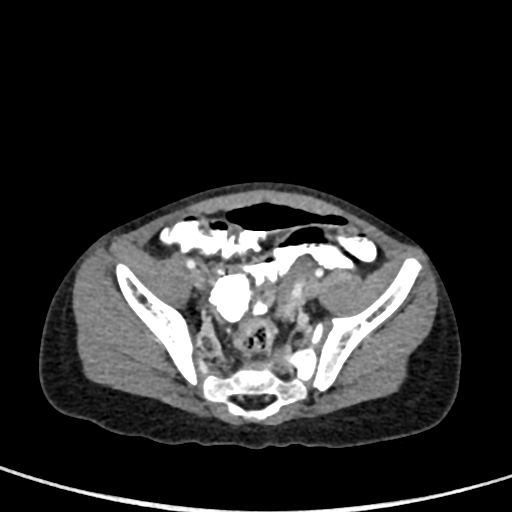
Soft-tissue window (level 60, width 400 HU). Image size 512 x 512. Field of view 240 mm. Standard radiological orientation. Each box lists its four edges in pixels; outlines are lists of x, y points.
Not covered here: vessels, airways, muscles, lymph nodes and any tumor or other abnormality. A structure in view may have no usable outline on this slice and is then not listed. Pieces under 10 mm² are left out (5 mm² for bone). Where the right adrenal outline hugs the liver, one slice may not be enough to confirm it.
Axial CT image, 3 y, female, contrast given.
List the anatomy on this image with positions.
Large intestine: outline (259, 201) (274, 201) (345, 216) (371, 237) (376, 247) (376, 258) (365, 262) (341, 247) (355, 266) (352, 269) (329, 270) (321, 266) (311, 269) (293, 284) (281, 318) (274, 317) (274, 302) (264, 315) (246, 311) (236, 322) (230, 323) (208, 301) (210, 270) (207, 262) (225, 265) (250, 262) (265, 254) (287, 232) (272, 239) (261, 251) (232, 260) (181, 250) (169, 253) (160, 249) (155, 239) (162, 227) (181, 215)
Rectum: left=232, top=314, right=273, bottom=356
Skeleton: outline (119, 264) (126, 266) (150, 292) (183, 318) (192, 346) (191, 360) (196, 377) (194, 384) (182, 374) (166, 347) (124, 297) (116, 273); outline (309, 348) (313, 350) (316, 360) (311, 376) (307, 380) (300, 380) (305, 387) (304, 397) (282, 405) (271, 415) (261, 419) (237, 415) (228, 409) (228, 405) (224, 401) (213, 401) (204, 394) (204, 381) (209, 376) (226, 380) (242, 370) (261, 371) (267, 369) (280, 381) (291, 383) (299, 378) (298, 369) (288, 360) (288, 357) with a hole (244, 392) (275, 393) (278, 399) (263, 410) (251, 412) (245, 412) (225, 399) (232, 393); left=312, top=324, right=322, bottom=343; outline (408, 258) (415, 259) (421, 267) (402, 302) (359, 341) (343, 362) (331, 384) (323, 390) (317, 388) (313, 383) (323, 345) (333, 327) (332, 320) (354, 316) (368, 308) (391, 285)
Outer skin contour: outline (242, 182) (285, 182) (326, 192) (370, 212) (425, 251) (451, 301) (461, 344) (457, 393) (447, 414) (436, 425) (409, 437) (343, 449) (168, 445) (103, 429) (59, 411) (48, 400) (38, 373) (42, 330) (62, 279) (80, 255) (110, 230) (147, 212) (203, 190)